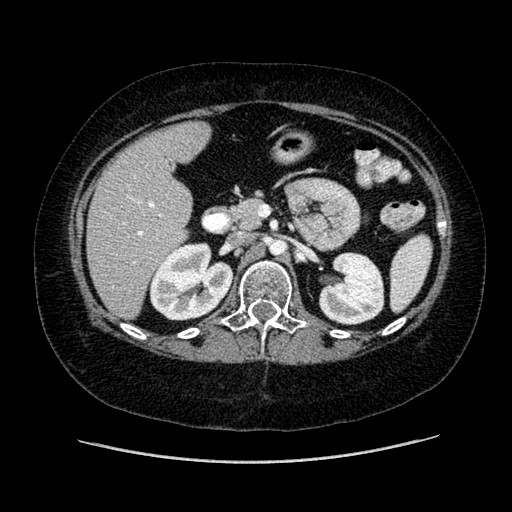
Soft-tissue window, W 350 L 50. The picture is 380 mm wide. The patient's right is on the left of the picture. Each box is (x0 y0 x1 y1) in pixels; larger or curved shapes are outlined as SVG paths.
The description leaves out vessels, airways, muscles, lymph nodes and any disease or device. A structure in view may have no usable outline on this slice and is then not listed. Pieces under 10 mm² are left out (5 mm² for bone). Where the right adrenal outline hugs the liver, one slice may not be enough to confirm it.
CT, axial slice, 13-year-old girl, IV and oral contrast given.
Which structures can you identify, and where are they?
Liver at outline M192 120L210 124L212 133L209 141L189 163L179 162L170 156L163 159L168 172L191 193L192 208L187 223L190 239L166 253L153 270L143 297L141 314L135 319H123L108 310L100 299L88 266L86 224L96 186L114 158L132 143L158 129Z. Right kidney: outline M202 243L210 250L208 268L216 262H223L230 267V285L220 301L207 312L192 318L171 319L152 303V279L171 252L184 245Z. Gallbladder at (165 158 174 171). Duodenum: (201 206 233 234); outline M296 218L313 231L312 243L305 240L297 230L293 223V220Z. Pancreas: (235 198 263 231). The vertebral canal is at (253 302 275 320). Stomach: (271 128 315 164). The small bowel is at outline M310 177L325 178L344 186L352 193L358 206L367 212L365 225L334 249L323 250L316 247L314 228L289 208L284 185Z. Left kidney: outline M343 252L363 254L376 265L381 274L384 293L383 307L374 317L361 323L343 324L333 321L323 313L319 305V294L324 286L343 282V277L331 268L333 259Z. The large bowel is at (354 140 407 188); (380 198 426 232). The spleen is at (389 234 432 314). Bone at (121 324 145 339); (178 328 198 337); outline M260 262L278 264L289 278L291 295L287 304V313L295 320L305 322V325L292 333L270 325L262 339V335L255 326H248L235 332L222 323L223 319L240 308L242 279L249 268Z with a hole M261 299L269 303L275 311L273 316L263 325L251 312L252 307Z; (330 330 349 337); (383 318 405 333); (438 222 445 226). Body surface (skin) at outline M205 62L313 64L378 78L411 99L451 146L471 182L481 211L485 232V280L471 337L456 364L437 385L396 409L349 423L297 432L225 431L187 427L116 409L91 395L64 368L42 327L34 281L36 222L50 178L80 128L116 92L150 74Z.